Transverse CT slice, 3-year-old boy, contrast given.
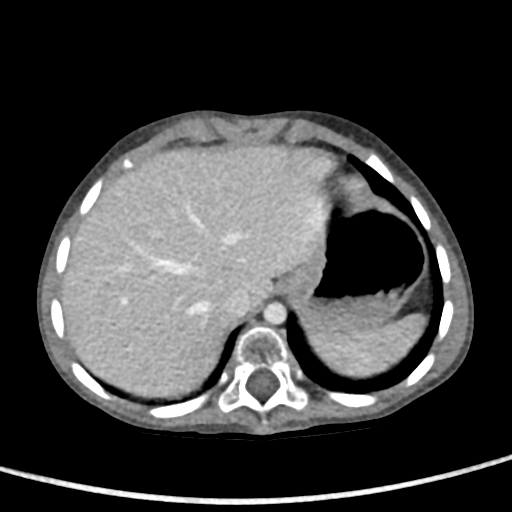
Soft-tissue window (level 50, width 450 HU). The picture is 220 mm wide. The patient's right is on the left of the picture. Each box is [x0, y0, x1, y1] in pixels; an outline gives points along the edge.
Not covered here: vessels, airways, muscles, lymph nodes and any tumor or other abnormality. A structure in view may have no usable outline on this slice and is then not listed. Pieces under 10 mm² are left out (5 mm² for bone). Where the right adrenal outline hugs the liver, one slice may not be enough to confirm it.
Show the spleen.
Outline 413,313 422,314 426,319 419,338 393,365 366,377 344,375 330,368 317,354 308,337 309,333 362,334.
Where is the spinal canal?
Outline 260,371 270,373 275,380 275,387 269,394 264,397 259,397 253,394 250,391 249,387 250,381 253,376.
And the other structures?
- Liver: outline 274,145 292,146 288,161 294,173 312,186 329,190 330,203 316,254 274,276 270,281 270,296 253,310 245,289 237,287 227,295 223,307 234,324 215,366 193,393 170,399 140,397 95,375 70,345 61,299 64,271 72,245 95,203 122,174 165,152 182,148
- Stomach: outline 353,200 379,201 399,211 423,242 427,255 426,269 406,301 381,324 351,333 315,331 304,324 289,302 282,289 282,281 320,253 324,225 332,206
- Left lung: outline 435,270 440,285 440,313 437,328 429,342 425,354 404,377 388,385 368,387 364,390 351,390 341,385 336,387 325,385 312,378 304,370 288,340 288,325 290,321 293,323 304,352 311,362 325,375 327,380 336,380 344,386 348,384 375,384 382,378 395,372 414,353 428,333 436,307 437,280 435,277; outline 419,265 421,266 418,273 410,281 402,281 387,288 378,287 374,291 357,291 352,289 350,291 335,295 330,293 320,293 318,291 325,274 399,275 409,272; outline 359,163 369,167 390,184 410,206 413,216 411,216 401,209 390,198 388,198 385,195 377,193 373,189 366,176 358,168 357,165
- Heart: outline 304,148 318,148 335,155 344,170 356,173 363,178 367,187 367,193 363,196 349,196 338,187 316,185 302,177 294,169 291,156 296,150
- Large intestine: [403, 289, 420, 311]
- Skeleton: [51, 300, 63, 336]; [56, 237, 70, 272]; outline 74,363 79,365 109,397 102,397 83,384 73,372 72,364; [80, 181, 101, 214]; outline 202,396 205,396 205,398 199,406 183,415 173,417 157,417 151,413 153,409 187,402; outline 259,326 273,329 282,341 286,351 286,356 282,361 289,368 289,378 293,385 306,396 307,402 302,408 297,409 284,403 262,411 247,405 240,405 226,412 220,408 220,397 234,380 236,368 242,364 238,359 238,340 246,332 with a hole 262,363 269,365 280,381 278,390 262,407 244,386 249,374; [330, 393, 374, 407]; [366, 155, 392, 181]; [407, 355, 433, 385]; [411, 197, 430, 228]; [437, 246, 450, 282]; [439, 301, 453, 337]
- Outer skin contour: outline 198,110 245,114 290,110 326,112 362,126 400,157 445,216 461,250 470,281 473,301 471,340 464,358 449,377 401,408 376,419 270,435 216,436 165,434 141,429 97,408 65,382 48,356 37,314 40,267 56,220 78,184 121,138 156,120